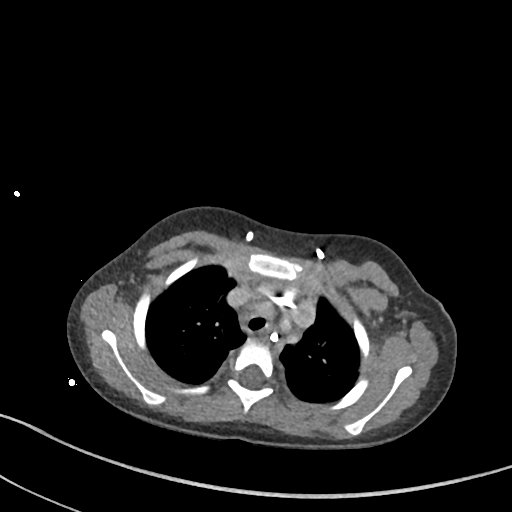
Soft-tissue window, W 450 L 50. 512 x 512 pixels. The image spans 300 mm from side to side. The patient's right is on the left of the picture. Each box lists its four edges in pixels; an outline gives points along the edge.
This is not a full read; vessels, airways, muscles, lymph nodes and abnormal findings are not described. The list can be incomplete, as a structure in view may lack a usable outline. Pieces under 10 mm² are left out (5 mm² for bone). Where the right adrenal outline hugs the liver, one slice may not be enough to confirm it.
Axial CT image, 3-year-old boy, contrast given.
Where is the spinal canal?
At left=239, top=365, right=264, bottom=389.
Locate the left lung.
Outline (322, 299) (353, 333) (359, 353) (355, 370) (357, 376) (340, 397) (332, 401) (307, 401) (296, 395) (288, 385) (286, 368) (280, 355) (287, 346) (294, 348) (304, 333) (315, 325) (318, 304); 17.5 cm².
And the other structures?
- Right lung: outline (208, 266) (222, 268) (226, 277) (234, 282) (216, 301) (218, 303) (222, 299) (235, 313) (244, 339) (240, 345) (227, 351) (210, 377) (200, 383) (189, 383) (171, 375) (154, 358) (146, 340) (146, 318) (152, 304) (177, 280) (193, 270); 27.1 cm²
- Esophagus: left=259, top=324, right=286, bottom=349; 1.5 cm²
- Bones: outline (106, 330) (110, 331) (114, 335) (117, 354) (131, 376) (138, 382) (140, 386) (154, 394) (161, 396) (163, 398) (161, 402) (149, 403) (144, 398) (139, 387) (124, 370) (112, 347) (103, 338) (102, 333); outline (146, 296) (149, 299) (149, 301) (147, 305) (143, 326) (143, 344) (140, 345) (136, 339) (134, 332) (134, 313) (138, 303) (141, 299); left=167, top=260, right=195, bottom=282; left=178, top=388, right=205, bottom=393; outline (231, 380) (235, 381) (243, 388) (248, 390) (258, 391) (265, 388) (269, 388) (271, 392) (268, 395) (255, 401) (246, 409) (240, 397) (229, 385) (229, 382); left=236, top=343, right=271, bottom=375; left=249, top=254, right=300, bottom=279; outline (362, 380) (366, 382) (366, 386) (361, 395) (350, 405) (336, 408) (336, 405); outline (405, 366) (411, 369) (409, 375) (400, 382) (388, 399) (365, 422) (361, 430) (357, 433) (351, 433) (347, 429) (347, 426) (367, 416) (370, 412) (373, 412) (381, 404) (391, 391) (396, 374) (401, 368); left=354, top=322, right=368, bottom=353
- Skin surface: outline (200, 206) (226, 208) (287, 230) (364, 236) (392, 250) (420, 285) (442, 305) (455, 329) (453, 376) (436, 408) (408, 433) (388, 443) (355, 449) (291, 449) (173, 431) (136, 419) (105, 400) (80, 375) (72, 356) (67, 333) (70, 306) (80, 288) (96, 271) (154, 224) (180, 210)